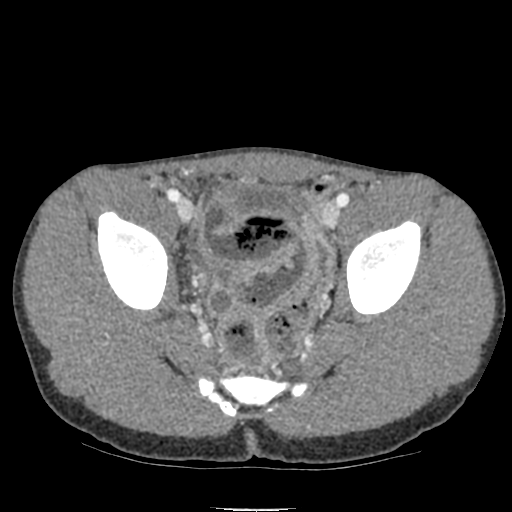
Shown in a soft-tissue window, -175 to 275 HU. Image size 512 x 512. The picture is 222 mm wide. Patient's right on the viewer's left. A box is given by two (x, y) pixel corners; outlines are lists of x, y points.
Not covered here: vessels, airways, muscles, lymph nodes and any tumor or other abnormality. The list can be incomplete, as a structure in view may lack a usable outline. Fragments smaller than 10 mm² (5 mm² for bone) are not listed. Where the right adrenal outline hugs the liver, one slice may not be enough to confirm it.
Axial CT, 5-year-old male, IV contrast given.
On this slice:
Small bowel: outline (216, 179) (237, 182) (233, 198) (241, 214) (289, 213) (302, 232) (303, 266) (298, 280) (257, 312) (238, 310) (216, 318) (206, 307) (206, 276) (194, 255) (194, 230) (202, 196)
Rectum: (219, 312)-(265, 369)
Bladder: (235, 184)-(292, 212)
Large bowel: outline (340, 176) (346, 178) (348, 188) (336, 192) (319, 207) (321, 227) (331, 238) (335, 249) (334, 270) (303, 340) (297, 360) (298, 368) (288, 373) (272, 354) (262, 315) (270, 302) (296, 286) (304, 272) (303, 193) (318, 180)
Bone: outline (107, 211) (112, 211) (119, 218) (153, 234) (165, 251) (168, 266) (166, 284) (161, 299) (151, 309) (142, 310) (126, 304) (107, 280) (98, 251) (98, 218); outline (201, 378) (213, 383) (212, 390) (223, 401) (227, 401) (231, 404) (236, 412) (234, 415) (231, 416) (226, 414) (221, 409) (218, 403) (212, 401) (206, 395) (202, 395) (199, 388) (199, 380); (221, 376)-(286, 404); (292, 384)-(306, 396); outline (406, 221) (414, 222) (420, 228) (420, 249) (412, 278) (397, 301) (386, 310) (376, 314) (360, 313) (349, 298) (346, 274) (348, 258) (354, 248) (366, 238) (395, 228)
Body surface (skin): outline (237, 147) (300, 150) (377, 168) (422, 174) (449, 189) (473, 211) (493, 250) (505, 290) (506, 306) (481, 375) (450, 417) (393, 451) (356, 461) (332, 464) (263, 460) (199, 462) (151, 459) (120, 451) (72, 426) (50, 406) (32, 372) (13, 303) (18, 253) (41, 204) (70, 177) (92, 166)